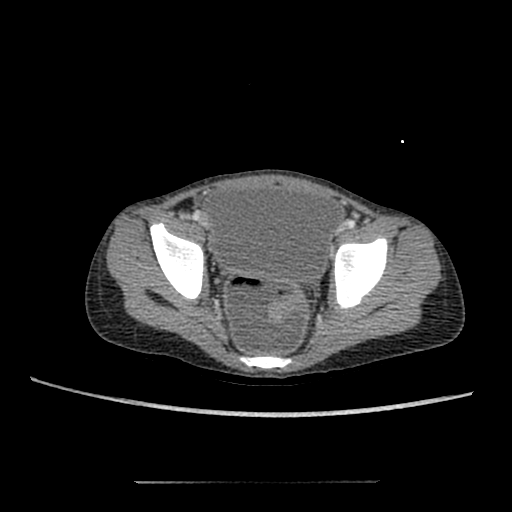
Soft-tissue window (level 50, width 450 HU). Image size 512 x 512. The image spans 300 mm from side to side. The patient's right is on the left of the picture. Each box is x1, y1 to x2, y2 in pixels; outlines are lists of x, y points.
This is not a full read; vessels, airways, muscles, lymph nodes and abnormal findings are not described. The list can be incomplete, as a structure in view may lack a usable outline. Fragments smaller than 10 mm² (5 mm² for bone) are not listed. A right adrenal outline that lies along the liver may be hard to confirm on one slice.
Pediatric CT, axial slice, 7-year-old boy, IV contrast given.
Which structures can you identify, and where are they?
- Bladder: outline [254, 185, 288, 186, 323, 194, 344, 207, 345, 213, 330, 237, 325, 271, 318, 279, 229, 272, 217, 263, 208, 236, 205, 198, 216, 188]
- Rectum: outline [229, 274, 288, 280, 299, 284, 306, 291, 309, 306, 305, 331, 301, 343, 295, 349, 283, 355, 249, 354, 235, 345, 223, 301]
- Bone: outline [159, 223, 162, 223, 170, 234, 193, 239, 202, 247, 203, 270, 201, 289, 194, 298, 187, 298, 177, 291, 165, 276, 158, 262, 150, 228, 154, 224]; x1=240 y1=356 x2=290 y2=368; outline [378, 238, 384, 238, 387, 246, 385, 266, 380, 278, 362, 296, 359, 303, 351, 307, 341, 307, 337, 302, 334, 273, 335, 256, 339, 248, 358, 243, 370, 243]
- Body surface (skin): outline [261, 169, 290, 170, 327, 180, 372, 202, 403, 212, 426, 226, 446, 250, 461, 287, 464, 320, 456, 337, 425, 351, 287, 379, 253, 379, 209, 371, 168, 357, 133, 351, 103, 338, 88, 318, 85, 288, 94, 253, 113, 219, 136, 202, 198, 180]